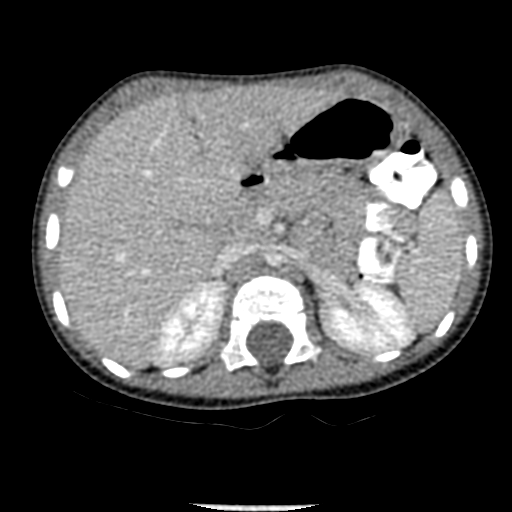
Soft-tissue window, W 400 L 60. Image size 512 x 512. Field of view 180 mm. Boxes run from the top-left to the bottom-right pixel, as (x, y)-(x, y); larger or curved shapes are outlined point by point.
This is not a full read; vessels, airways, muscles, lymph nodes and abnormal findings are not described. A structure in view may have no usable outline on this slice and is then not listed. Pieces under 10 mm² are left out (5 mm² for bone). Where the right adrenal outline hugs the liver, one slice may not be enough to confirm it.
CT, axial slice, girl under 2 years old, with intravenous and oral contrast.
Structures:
- Vertebral canal: (247, 324)-(291, 364)
- Liver: outline (278, 85) (322, 87) (329, 93) (277, 134) (235, 180) (215, 227) (217, 275) (188, 286) (173, 301) (161, 320) (145, 366) (131, 365) (104, 353) (80, 330) (63, 290) (60, 269) (61, 236) (70, 192) (80, 162) (93, 138) (110, 120) (153, 98) (223, 87)
- Spleen: outline (439, 187) (447, 191) (459, 216) (463, 234) (462, 265) (455, 293) (445, 313) (431, 329) (423, 333) (400, 292) (398, 268) (414, 235) (424, 202)
- Stomach: outline (350, 97) (371, 100) (393, 115) (393, 134) (382, 151) (356, 162) (292, 162) (273, 157) (274, 148) (313, 114) (332, 102)
- Pancreas: outline (271, 188) (282, 188) (297, 193) (315, 206) (327, 227) (333, 247) (355, 268) (357, 276) (354, 281) (345, 280) (323, 266) (307, 248) (297, 224) (268, 210) (265, 205) (265, 194)
- Duodenum: outline (262, 155) (266, 156) (273, 164) (276, 169) (275, 174) (265, 186) (249, 198) (242, 208) (238, 218) (235, 237) (228, 240) (218, 239) (218, 223) (232, 189) (246, 168)
- Large bowel: outline (410, 130) (420, 135) (437, 169) (437, 180) (412, 216) (391, 282) (365, 280) (358, 273) (357, 258) (366, 230) (366, 205) (374, 192) (368, 174) (396, 144) (401, 134)
- Right kidney: outline (201, 281) (219, 282) (225, 288) (223, 316) (215, 340) (206, 352) (196, 357) (169, 367) (156, 368) (153, 359) (169, 313) (182, 295)
- Left kidney: outline (359, 281) (389, 288) (399, 298) (416, 327) (415, 338) (410, 344) (396, 350) (364, 355) (341, 347) (325, 333) (319, 318) (320, 301) (349, 289)
- Bone: (46, 214)-(59, 248); (53, 292)-(68, 325); (58, 167)-(73, 186); (102, 358)-(129, 377); (163, 367)-(187, 377); outline (260, 276) (283, 279) (298, 291) (302, 299) (303, 307) (300, 311) (305, 315) (307, 338) (320, 350) (314, 359) (310, 357) (286, 363) (285, 358) (294, 341) (292, 333) (281, 321) (260, 318) (250, 327) (245, 338) (246, 348) (256, 362) (231, 370) (226, 367) (220, 355) (230, 340) (232, 320) (239, 318) (233, 315) (234, 298) (244, 284); (376, 350)-(399, 362); (435, 312)-(453, 336); (451, 177)-(467, 207); (466, 236)-(477, 266)
- Body surface (skin): outline (329, 64) (366, 68) (405, 87) (442, 121) (469, 160) (487, 206) (492, 256) (485, 296) (465, 335) (441, 360) (413, 378) (376, 393) (345, 399) (292, 401) (230, 410) (189, 410) (127, 397) (88, 376) (60, 346) (44, 317) (34, 285) (31, 260) (32, 220) (38, 189) (53, 152) (69, 128) (108, 88) (140, 72) (252, 73)